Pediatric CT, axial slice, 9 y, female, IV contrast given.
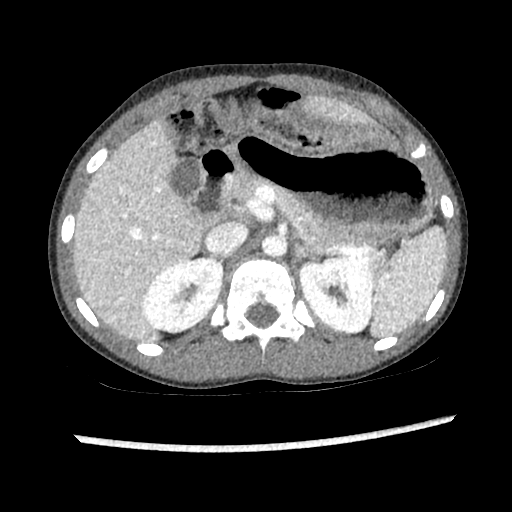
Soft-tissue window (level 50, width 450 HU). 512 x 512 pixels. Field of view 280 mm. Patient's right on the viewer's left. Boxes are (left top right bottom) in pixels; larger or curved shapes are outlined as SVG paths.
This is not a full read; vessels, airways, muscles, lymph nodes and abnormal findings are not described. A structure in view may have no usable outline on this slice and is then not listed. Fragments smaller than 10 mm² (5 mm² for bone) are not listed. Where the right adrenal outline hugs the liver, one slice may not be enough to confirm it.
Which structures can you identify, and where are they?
Liver at outline M151 120L161 125L171 146L172 161L164 174L165 184L177 198L196 211L201 220L202 235L191 256L166 265L144 288L139 299V311L158 337L139 343L109 326L86 298L74 267V236L80 204L88 184L104 162Z; outline M314 95L325 96L350 104L366 113L376 122L373 124L345 123L311 115L302 109L301 104L305 98Z; 54.3 cm². The right kidney is at outline M202 257L215 258L223 267L221 289L212 308L198 322L181 331L167 332L152 326L145 319L141 305L149 285L170 266Z; 13.5 cm². Large intestine: outline M262 85L301 93V111L314 118L352 125H381L391 131L402 146L382 143L304 152L257 131L247 130L224 144L197 154L174 150L159 119L161 114L204 97L222 101L232 95L242 100Z; 27.1 cm². Gallbladder at (165 157 203 201); 3.8 cm². Duodenum at outline M228 144L231 146L239 166L225 189L226 214L220 222L204 230L199 212L189 204L202 189L206 181L200 156L211 148L222 147Z; 7.1 cm². Pancreas at outline M241 169L259 178L261 181L254 188L252 196L245 203L240 207L231 208L226 197V191Z; outline M273 185L294 197L309 214L326 226L340 231L369 232L380 239L379 244L376 246L344 248H323L312 245L304 238L293 217L276 203L272 188Z; 9.1 cm². Stomach at outline M248 132L260 134L291 150L310 154L377 145L399 148L421 166L429 180L435 206L433 218L422 228L388 242L367 229L331 226L312 214L292 193L242 164L235 150V141Z; 38.1 cm². Spinal canal: (245 302 279 328). Left adrenal gland at (293 242 320 262). Left kidney: outline M341 256L365 257L372 269L371 316L367 324L356 332L340 331L324 324L306 301L300 282V269L306 262L322 263L326 259Z; 13.7 cm². Spleen at outline M437 225L444 229L448 256L434 297L418 318L404 329L386 337L372 336V297L380 274L404 244Z; 16.5 cm². Bones: (61 215 74 242); (76 298 98 326); (86 149 107 172); (137 343 162 356); (211 304 224 325); outline M253 259L280 264L292 278V304L295 307L301 300L314 323L312 327L303 324L304 331L296 341L288 336H274L262 349L260 338L253 333L233 340L224 336L222 330L229 324L226 310L231 278L244 262Z with a hole M265 301L273 304L280 315L270 326L262 329L250 323L244 312L254 302Z; (374 336 397 350); (411 144 425 157); (424 290 444 320); (440 195 453 217). The skin surface is at outline M263 63L318 64L355 73L385 90L427 130L447 159L465 205L467 257L459 294L447 318L429 339L403 359L366 377L318 385L271 381H250L215 389H181L163 385L102 356L87 345L65 320L56 301L48 261V235L56 194L70 161L84 141L146 83L169 72L194 66Z.